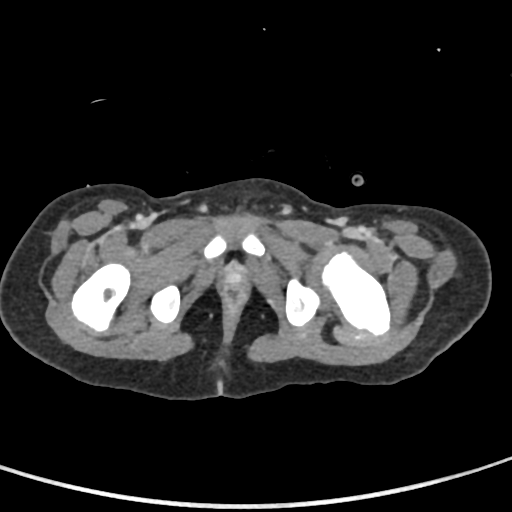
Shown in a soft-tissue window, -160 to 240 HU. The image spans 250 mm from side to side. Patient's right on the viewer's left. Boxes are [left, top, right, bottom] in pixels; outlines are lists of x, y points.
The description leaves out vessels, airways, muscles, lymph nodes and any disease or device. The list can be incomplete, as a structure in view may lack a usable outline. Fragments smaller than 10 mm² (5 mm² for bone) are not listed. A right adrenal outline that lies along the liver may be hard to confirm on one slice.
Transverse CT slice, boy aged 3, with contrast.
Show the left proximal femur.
Outline 343,250 348,252 355,262 381,285 390,316 390,326 386,332 374,335 351,324 344,317 334,296 323,286 321,275 325,265 334,255.
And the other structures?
- Right proximal femur: outline 115,263 121,264 129,271 129,286 111,316 109,327 105,331 96,331 86,326 73,314 71,307 72,298 77,289 99,268
- Rectum: outline 230,286 241,287 246,292 246,297 244,301 235,310 230,309 226,305 222,295 223,290
- Other bones: outline 169,286 175,287 179,293 179,308 175,317 172,320 168,322 163,322 154,315 152,312 151,304 154,296 158,292; [204, 237, 225, 257]; [243, 235, 263, 254]; outline 292,280 295,280 302,286 312,290 318,298 318,304 313,315 301,325 295,325 291,323 286,314 287,289 289,283
- Skin surface: outline 240,178 267,178 282,182 327,204 409,204 433,208 460,220 479,237 491,266 491,292 483,314 458,341 424,369 402,381 385,385 351,382 297,384 247,397 219,396 189,401 163,399 86,383 37,359 1,329 1,265 32,221 59,196 94,184 126,184 164,196